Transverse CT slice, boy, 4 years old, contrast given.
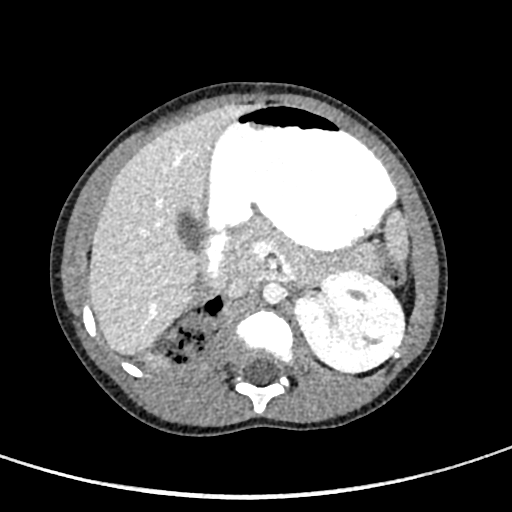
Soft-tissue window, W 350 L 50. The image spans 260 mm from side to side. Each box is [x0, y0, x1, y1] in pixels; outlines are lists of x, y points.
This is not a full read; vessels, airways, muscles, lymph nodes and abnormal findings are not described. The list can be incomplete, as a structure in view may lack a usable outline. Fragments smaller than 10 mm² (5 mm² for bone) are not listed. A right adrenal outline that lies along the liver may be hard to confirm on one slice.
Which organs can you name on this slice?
Liver, large intestine, gallbladder, duodenum, stomach, pancreas, spinal canal, left kidney and spleen.
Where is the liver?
Outline 229,104 257,105 233,117 213,143 205,182 205,217 189,206 180,207 172,217 172,232 177,244 198,262 193,296 141,349 131,354 118,353 106,341 90,299 92,248 110,185 121,168 152,139 198,114; 51.0 cm².
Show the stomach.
Outline 282,103 312,109 337,122 365,144 389,172 396,189 396,201 370,233 357,243 334,252 309,249 288,238 259,211 232,229 208,225 209,165 220,133 245,112; 52.9 cm².
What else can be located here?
- Large intestine: outline 200,282 206,282 222,291 228,303 225,327 207,356 191,367 179,369 161,368 137,361 134,355 146,347 187,307 195,296; outline 382,221 384,230 383,238 388,253 398,262 407,262 407,280 403,285 396,288 392,288 386,285 376,277 376,251 366,241 366,239; 14.5 cm²
- Gallbladder: outline 183,208 189,208 196,212 205,221 209,229 201,256 197,257 185,250 176,238 174,232 174,217 176,213; 3.3 cm²
- Duodenum: outline 213,230 228,231 231,235 229,249 224,261 224,274 227,280 223,288 217,287 200,277 200,259 204,254 210,232; 3.4 cm²
- Pancreas: outline 258,213 290,241 311,252 334,254 358,244 367,244 375,254 375,273 370,274 356,268 345,269 323,277 317,284 309,286 292,272 277,249 269,241 262,239 253,247 253,254 260,263 256,272 230,278 226,273 226,260 234,233; 11.7 cm²
- Spinal canal: outline 257,355 269,356 275,360 279,366 276,376 266,383 259,384 254,382 246,375 245,372 245,364 251,358
- Left kidney: outline 349,270 367,274 385,285 396,297 405,321 398,347 378,365 356,373 343,372 323,362 306,341 294,311 294,304 299,298 314,296 320,291 322,280; 21.4 cm²
- Spleen: outline 394,209 397,209 401,214 407,237 408,253 407,256 401,261 396,259 391,254 388,249 385,238 386,220 390,212; 2.4 cm²
- Bones: [83, 306, 95, 335]; [122, 362, 142, 376]; outline 282,377 284,377 287,380 287,385 281,385 284,390 283,392 271,397 266,402 263,410 259,413 255,411 253,402 250,397 240,393 235,388 236,385 240,382 245,382 256,387 264,388 275,383 278,384; outline 262,310 274,313 282,318 289,326 292,338 289,348 291,354 289,360 286,361 282,359 281,356 275,355 274,352 264,347 250,347 237,332 237,327 243,320
- Skin surface: outline 224,82 294,84 322,92 354,109 397,146 417,176 437,219 447,263 445,313 437,341 418,371 397,394 349,423 317,430 256,428 204,437 176,435 156,429 125,411 100,387 71,347 56,316 50,289 52,238 60,211 80,176 113,138 148,112 192,90